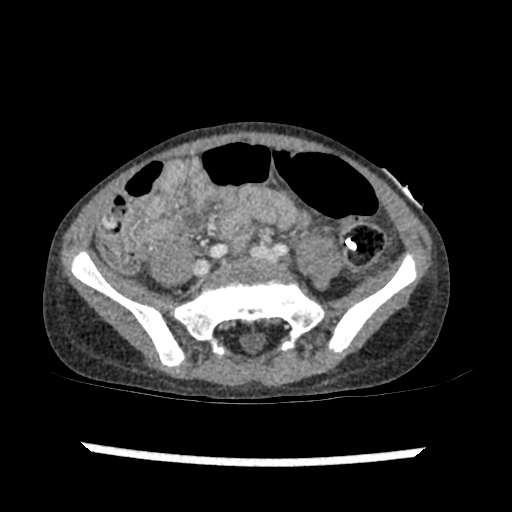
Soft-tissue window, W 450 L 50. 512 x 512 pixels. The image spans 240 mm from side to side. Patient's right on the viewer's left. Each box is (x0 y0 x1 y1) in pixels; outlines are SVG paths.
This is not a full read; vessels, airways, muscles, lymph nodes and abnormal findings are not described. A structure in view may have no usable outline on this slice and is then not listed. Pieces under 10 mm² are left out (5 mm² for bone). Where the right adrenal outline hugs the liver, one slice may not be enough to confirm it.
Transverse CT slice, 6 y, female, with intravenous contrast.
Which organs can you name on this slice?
Large intestine and small intestine.
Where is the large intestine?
At (95 217 141 275); outline M235 140L262 142L297 151H323L351 163L373 184L379 196L381 210L375 223L388 238L381 256L365 271H352L340 248L339 224L304 205L274 173L268 183L261 185H214L202 167L199 154L212 146Z; 27.4 cm².
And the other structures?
- Small intestine: outline M195 154L212 186L274 188L310 214L309 224L303 229L288 231L262 226L243 254L235 257L230 247L216 234L219 215L213 212L186 239L161 244L144 261L123 221L103 213L125 180L142 165L154 159Z; 25.3 cm²
- Bones: outline M82 252L89 257L102 277L118 293L134 302L151 307L160 314L183 354V358L179 363L176 365H166L163 363L152 339L129 309L75 276L72 271V263L76 256Z; outline M271 282L295 285L323 312L320 320L297 336L286 349L283 345L292 338V327L281 317L227 319L213 328L208 339H198L174 314L178 307L193 301L208 290Z; outline M407 256L411 257L414 263V279L382 303L363 323L346 347L340 351L332 349L330 341L336 326L347 311L355 304L380 290L395 275Z
- Skin surface: outline M242 122L288 124L315 132L376 166L398 187L410 206L426 212L442 240L449 271L447 308L429 351L406 373L382 385L327 394L263 399H214L163 393L98 381L73 371L55 352L43 316L48 255L65 216L93 187L162 142L191 130Z